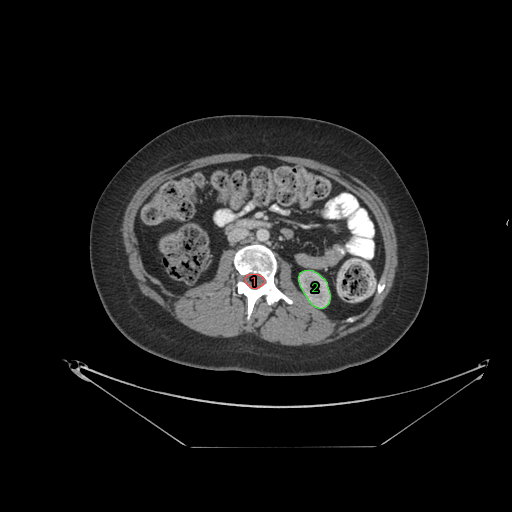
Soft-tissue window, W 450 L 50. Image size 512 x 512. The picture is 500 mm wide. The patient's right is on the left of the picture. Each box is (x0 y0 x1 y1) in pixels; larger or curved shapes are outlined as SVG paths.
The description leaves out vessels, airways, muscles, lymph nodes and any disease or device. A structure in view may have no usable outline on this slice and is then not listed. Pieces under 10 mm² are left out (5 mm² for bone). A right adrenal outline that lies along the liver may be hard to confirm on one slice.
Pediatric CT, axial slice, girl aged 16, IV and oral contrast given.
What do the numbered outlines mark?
1: spinal canal
2: left kidney
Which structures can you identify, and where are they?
| Label | Position |
|---|---|
| Large intestine | outline M197 172L203 175L204 185L202 188L198 185L195 186L197 202L194 203L196 210L191 218L186 221L167 218L154 224H147L142 220V207L152 200L163 184L171 179L176 181L182 178L190 179Z; (158 223 210 285); (210 170 247 209); outline M282 165L291 167L301 165L308 172L327 178L331 183L329 193L321 199L314 200L308 207L303 209L297 200L288 205H282L275 198H272L265 206L256 205L252 196L250 172L257 166H264L273 170Z; (336 258 376 303); 92.5 cm² |
| Small intestine | outline M250 200L255 206L252 210L221 227L214 222L212 217L214 212L218 209L229 208L233 212L237 213Z; outline M274 203L283 209H288L290 211L289 215H283L270 210L269 207Z; (280 228 293 239); outline M343 192L350 193L357 199L359 206L367 211L368 217L374 226L373 257L366 259L346 253L338 262L329 267L315 269L300 265L295 259L296 254L302 252L311 256H322L328 248L337 243L343 244L352 236L345 218L327 219L321 215V211L327 201Z; 33.3 cm² |
| Duodenum | outline M243 219H255L266 221L269 222L271 226H258L250 228L236 227L227 233L225 232L226 226L233 222Z; 3.4 cm² |
| Spinal canal | (245 274 264 288) |
| Left kidney | (298 270 330 308); 8.5 cm² |
| Bones | outline M255 244L264 246L273 254L276 262L273 282L276 288L292 302L288 303L281 297L277 301L269 304L266 299L267 296L263 294L256 300L253 309L249 314L247 312V297L243 293H238L237 285L239 282H243L249 288L256 290L263 286L266 283V280L257 271L258 267L256 265L251 268L250 272L242 275L235 266L234 258L238 251Z; (378 286 383 290) |
| Skin surface | outline M230 114L299 116L343 126L371 142L404 183L427 237V285L419 312L410 327L378 357L333 373L297 377L200 369L169 361L140 348L125 337L108 316L90 265V226L104 189L143 146L163 132L191 120Z |